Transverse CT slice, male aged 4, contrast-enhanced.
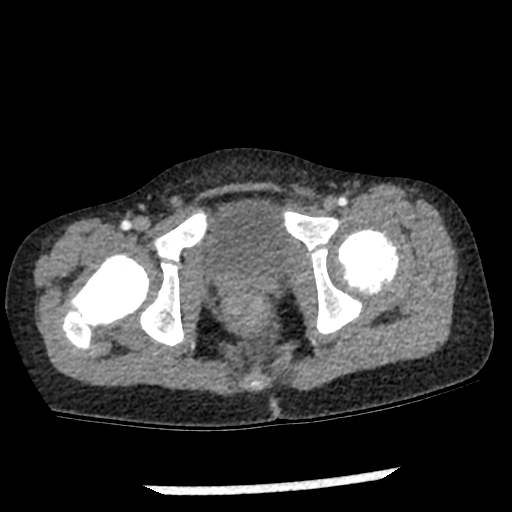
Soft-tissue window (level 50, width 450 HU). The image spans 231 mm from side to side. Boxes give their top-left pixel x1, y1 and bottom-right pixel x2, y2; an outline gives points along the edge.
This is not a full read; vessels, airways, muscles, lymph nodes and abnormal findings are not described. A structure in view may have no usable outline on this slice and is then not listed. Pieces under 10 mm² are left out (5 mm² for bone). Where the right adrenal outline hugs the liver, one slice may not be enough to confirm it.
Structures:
Bladder: outline [248, 200, 268, 201, 277, 208, 291, 249, 291, 266, 282, 277, 275, 280, 216, 282, 210, 277, 206, 266, 210, 226, 224, 206]
Rectum: x1=222 y1=292 x2=272 y2=332
Prostate gland: x1=217 y1=282 x2=267 y2=295
Upper right femur: outline [115, 256, 127, 257, 143, 270, 147, 278, 145, 296, 141, 303, 127, 314, 103, 325, 91, 325, 89, 347, 78, 348, 64, 335, 63, 319, 71, 307, 74, 296, 107, 259]
Head of the left femur: outline [366, 230, 379, 232, 387, 237, 395, 246, 398, 256, 397, 271, 393, 280, 384, 289, 373, 294, 351, 286, 345, 280, 340, 264, 340, 249, 343, 243, 357, 232]
Remaining bones: x1=140 y1=262 x2=183 y2=345; outline [197, 213, 203, 213, 205, 216, 206, 226, 202, 237, 193, 245, 189, 247, 183, 247, 180, 250, 177, 261, 159, 255, 155, 245, 156, 240]; x1=284 y1=211 x2=338 y2=250; outline [322, 248, 327, 250, 326, 270, 332, 285, 361, 304, 360, 311, 355, 318, 329, 333, 322, 333, 317, 327, 318, 295, 311, 257, 315, 251]
Body surface (skin): outline [229, 148, 274, 150, 341, 170, 409, 178, 434, 186, 446, 194, 460, 209, 471, 229, 491, 303, 493, 337, 482, 366, 455, 385, 405, 401, 312, 421, 278, 421, 241, 429, 184, 430, 73, 415, 52, 406, 24, 362, 3, 302, 4, 285, 21, 244, 34, 230, 54, 218, 117, 199, 172, 166]